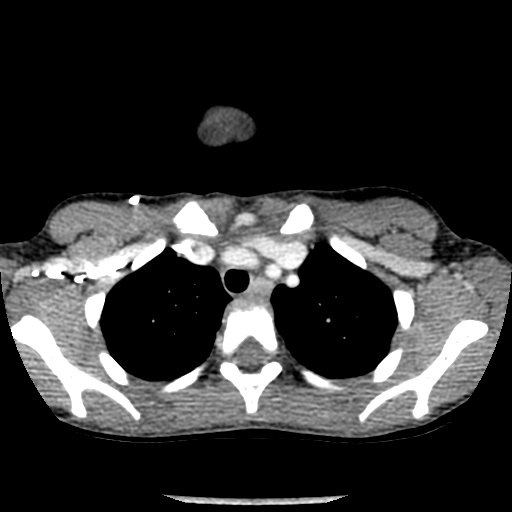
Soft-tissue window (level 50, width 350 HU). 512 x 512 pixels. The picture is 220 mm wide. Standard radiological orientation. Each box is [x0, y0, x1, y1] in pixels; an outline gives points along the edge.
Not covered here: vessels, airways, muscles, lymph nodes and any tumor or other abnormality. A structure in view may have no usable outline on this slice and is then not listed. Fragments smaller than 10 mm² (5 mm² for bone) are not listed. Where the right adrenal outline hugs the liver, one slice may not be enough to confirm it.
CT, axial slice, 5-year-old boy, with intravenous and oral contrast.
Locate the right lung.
Outline 166,249 191,264 215,270 229,299 204,360 177,377 145,379 127,371 113,357 102,330 102,313 111,290.
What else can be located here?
- Spinal canal: [236, 340, 265, 367]
- Left lung: outline 319,244 325,244 376,278 387,288 393,300 396,324 387,351 372,369 358,375 328,377 307,367 292,354 276,325 272,293 279,285 295,288 300,284 299,270
- Esophagus: [250, 277, 272, 296]
- Bones: outline 25,316 38,319 49,330 60,353 71,365 80,372 119,392 128,400 139,414 139,417 136,419 125,407 109,395 95,388 87,387 80,391 80,397 86,412 85,416 80,417 73,413 70,395 59,378 31,346 21,343 13,335 12,327; [84, 293, 105, 327]; [100, 353, 126, 384]; [132, 241, 164, 269]; [168, 370, 196, 389]; [174, 201, 217, 235]; outline 225,362 234,364 238,371 244,375 257,375 261,372 262,368 266,364 272,362 277,362 280,365 281,370 264,387 258,397 257,407 255,411 251,413 247,411 246,402 240,391 229,379 222,375 220,368 221,365; [221, 307, 276, 352]; [280, 204, 312, 233]; [331, 238, 365, 267]; outline 463,320 480,321 487,326 487,331 480,338 465,346 433,384 427,397 428,410 426,413 419,417 414,416 412,410 416,405 418,393 414,389 407,389 384,400 363,420 359,418 371,401 381,393 424,372 441,353 452,330; [375, 350, 400, 382]; [394, 291, 413, 328]
- Skin surface: outline 361,186 388,186 409,191 429,203 459,233 510,258 510,305 491,355 468,396 444,416 414,429 366,438 266,431 131,438 90,432 70,425 54,412 38,390 20,355 1,305 4,300 0,247 1,242 18,240 33,233 64,200 90,192 254,194; [197, 103, 254, 147]